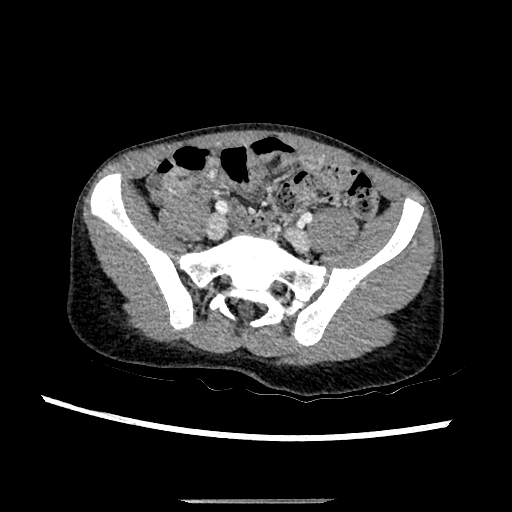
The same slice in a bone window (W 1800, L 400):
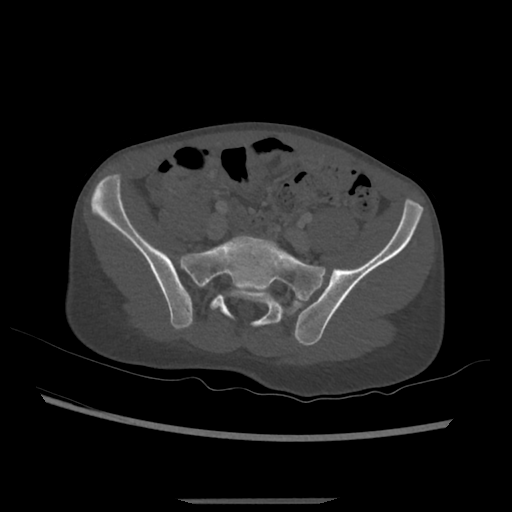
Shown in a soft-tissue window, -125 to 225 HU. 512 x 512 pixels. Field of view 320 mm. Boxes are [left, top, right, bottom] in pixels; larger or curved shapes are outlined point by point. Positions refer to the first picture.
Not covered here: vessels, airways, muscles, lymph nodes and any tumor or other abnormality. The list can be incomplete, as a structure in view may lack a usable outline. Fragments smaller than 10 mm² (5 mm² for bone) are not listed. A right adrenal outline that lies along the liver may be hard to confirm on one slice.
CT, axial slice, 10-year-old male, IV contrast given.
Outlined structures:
Small intestine: outline 267,135 277,136 323,162 315,168 295,165 276,176 258,203 230,192 247,212 244,218 246,232 230,232 229,207 225,199 210,201 194,195 181,195 159,205 152,202 146,178 165,156 179,146 239,145
Large intestine: outline 326,161 361,169 368,175 378,194 372,219 360,221 341,206 316,201 308,204 291,222 274,219 260,227 246,227 245,221 250,214 270,209 267,192 274,183 296,167 314,170
Bones: outline 112,174 120,175 121,199 130,223 147,242 168,256 179,280 191,298 192,322 187,327 177,329 171,324 164,295 149,264 139,250 120,232 92,213 90,200 94,188 100,180; outline 243,235 271,240 302,262 325,268 320,287 292,313 286,310 292,307 297,298 295,292 278,279 269,285 265,291 284,309 276,323 251,325 251,322 267,313 268,306 263,302 230,295 236,287 229,274 218,274 200,287 180,267 182,256 211,249; outline 218,294 221,294 224,297 224,303 229,312 233,316 233,318 225,315 220,311 218,307 214,309 210,307 212,300; outline 407,198 422,206 423,211 406,246 355,285 334,312 321,337 315,343 301,344 294,336 298,315 320,296 334,268 358,267 385,246 399,223
Skin surface: outline 240,122 297,126 326,134 405,176 425,194 435,213 441,236 444,318 439,347 418,374 385,387 302,396 270,389 230,370 160,369 114,361 92,350 74,332 66,306 70,238 78,198 91,176 111,156 130,146 199,128